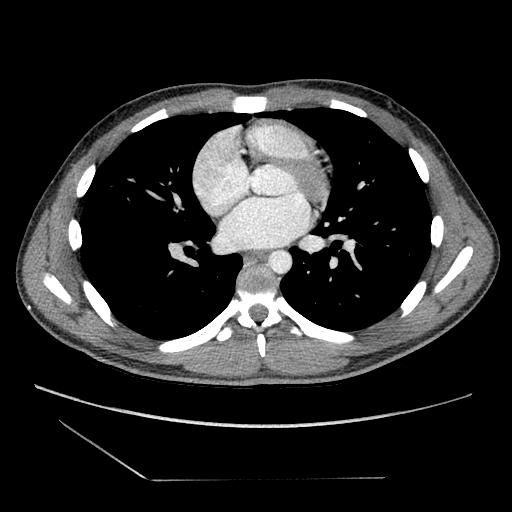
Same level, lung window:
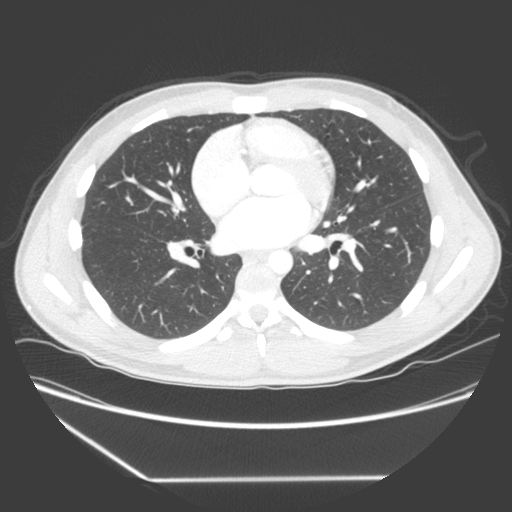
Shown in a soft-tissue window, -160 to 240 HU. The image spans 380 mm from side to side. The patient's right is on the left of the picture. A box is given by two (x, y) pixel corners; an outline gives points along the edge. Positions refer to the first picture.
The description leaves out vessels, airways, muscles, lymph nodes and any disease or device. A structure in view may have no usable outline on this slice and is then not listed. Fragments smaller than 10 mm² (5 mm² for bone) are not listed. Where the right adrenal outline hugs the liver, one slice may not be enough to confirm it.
Axial CT, male aged 15, with intravenous and oral contrast.
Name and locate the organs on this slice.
- Spinal canal: (249, 304)-(267, 320)
- Right lung: outline (219, 112) (246, 114) (248, 117) (240, 123) (218, 129) (205, 140) (193, 161) (191, 188) (215, 227) (214, 233) (205, 241) (210, 251) (215, 256) (238, 254) (241, 257) (233, 294) (222, 310) (192, 333) (170, 339) (149, 337) (123, 323) (112, 312) (84, 270) (80, 224) (84, 198) (96, 171) (129, 136) (160, 120) with a hole (132, 176) (136, 180) (135, 184) (125, 179) with a hole (170, 180) (170, 188) (182, 198) (185, 208) (177, 214) (171, 210) (171, 193) (158, 183) with a hole (144, 187) (168, 201) (153, 199) (143, 190) with a hole (182, 239) (191, 239) (199, 244) (197, 251) (185, 248) (186, 254) (200, 264) (198, 268) (178, 262) (169, 255) (167, 243)
- Left lung: outline (313, 108) (342, 110) (365, 118) (398, 144) (407, 153) (423, 184) (431, 214) (429, 255) (415, 284) (390, 313) (359, 329) (332, 329) (310, 320) (286, 300) (280, 288) (282, 279) (294, 263) (292, 249) (311, 255) (338, 240) (341, 243) (339, 248) (349, 255) (357, 269) (362, 270) (354, 252) (356, 245) (361, 243) (347, 233) (330, 233) (323, 237) (314, 232) (322, 221) (332, 193) (334, 165) (328, 152) (301, 127) (268, 114) (279, 110) (290, 112) with a hole (362, 179) (369, 185) (357, 191) (355, 186) with a hole (339, 215) (344, 215) (346, 218) (338, 222) with a hole (336, 254) (338, 266) (331, 270) (327, 264) (329, 256)
- Heart: outline (256, 119) (285, 121) (319, 144) (331, 164) (329, 195) (318, 222) (291, 245) (281, 248) (249, 247) (215, 254) (210, 250) (210, 244) (217, 226) (194, 190) (195, 161) (213, 135)
- Esophagus: (246, 248)-(265, 259)
- Bones: outline (52, 276) (58, 281) (70, 297) (68, 303) (53, 293) (44, 283) (44, 280) (47, 277) (50, 278); (68, 220)-(81, 249); outline (90, 166) (94, 167) (93, 176) (85, 192) (79, 196) (76, 190) (78, 183) (84, 172); outline (84, 282) (89, 283) (106, 303) (109, 309) (109, 319) (111, 322) (110, 325) (102, 319) (90, 303) (84, 291); outline (162, 109) (165, 110) (166, 117) (157, 119) (136, 131) (132, 130) (132, 128) (136, 124); outline (240, 293) (250, 295) (269, 293) (273, 295) (274, 301) (283, 298) (292, 309) (312, 323) (347, 334) (351, 338) (345, 342) (337, 343) (307, 335) (295, 321) (279, 309) (277, 310) (280, 317) (279, 321) (263, 326) (262, 323) (268, 315) (268, 309) (261, 303) (255, 303) (248, 308) (248, 314) (253, 320) (254, 326) (242, 325) (238, 320) (241, 315) (238, 310) (219, 329) (222, 331) (227, 328) (230, 331) (229, 337) (226, 339) (219, 340) (216, 334) (207, 341) (185, 350) (165, 352) (161, 349) (164, 343) (189, 336) (205, 327) (224, 311) (233, 300) (239, 302) (242, 299); (234, 96)-(265, 112); (257, 334)-(265, 356); outline (332, 100) (337, 100) (359, 108) (365, 113) (365, 115) (361, 116) (346, 109) (332, 107); outline (420, 282) (423, 282) (425, 284) (423, 294) (413, 309) (409, 313) (404, 315) (402, 303) (415, 286); outline (410, 149) (414, 150) (424, 161) (428, 171) (427, 181) (424, 181) (418, 173) (410, 156); (431, 216)-(443, 246); outline (468, 246) (472, 249) (472, 253) (463, 269) (441, 290) (437, 292) (435, 288) (438, 283) (449, 271) (460, 252)
- Skin surface: outline (302, 78) (351, 82) (388, 96) (430, 129) (469, 186) (497, 236) (499, 262) (488, 289) (459, 322) (418, 349) (353, 377) (323, 383) (211, 387) (157, 381) (125, 373) (64, 344) (34, 319) (24, 305) (16, 283) (20, 245) (44, 191) (72, 149) (95, 124) (123, 104) (171, 86) (201, 82) (265, 84)